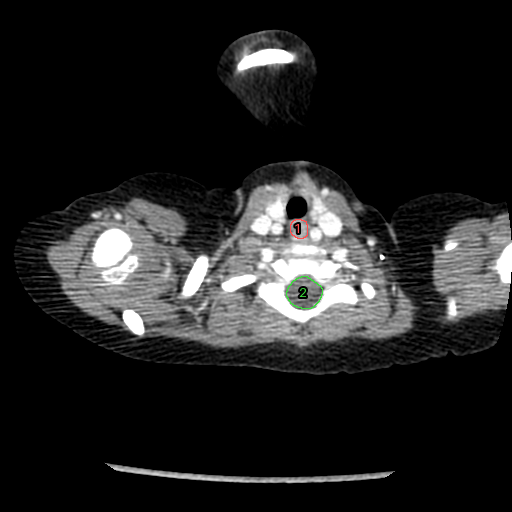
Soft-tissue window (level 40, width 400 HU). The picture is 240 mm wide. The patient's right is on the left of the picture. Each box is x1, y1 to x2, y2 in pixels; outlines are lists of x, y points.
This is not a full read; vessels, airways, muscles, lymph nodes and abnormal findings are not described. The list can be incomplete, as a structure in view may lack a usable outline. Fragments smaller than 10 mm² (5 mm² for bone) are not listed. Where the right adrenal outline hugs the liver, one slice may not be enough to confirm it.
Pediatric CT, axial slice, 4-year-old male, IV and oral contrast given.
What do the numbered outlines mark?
1: esophagus
2: spinal canal
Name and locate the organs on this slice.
Spinal canal: x1=286 y1=276 x2=322 y2=308
Esophagus: x1=290 y1=219 x2=307 y2=238
Skeleton: x1=92 y1=228 x2=137 y2=283; x1=123 y1=310 x2=144 y2=334; outline [201, 256, 207, 259, 208, 266, 205, 275, 199, 287, 191, 295, 185, 296, 182, 293, 183, 287, 194, 263]; x1=222 y1=274 x2=256 y2=291; outline [264, 49, 284, 50, 291, 54, 293, 58, 288, 62, 276, 62, 263, 65, 255, 65, 241, 70, 238, 69, 238, 64, 245, 56]; outline [292, 258, 308, 258, 320, 264, 321, 260, 340, 264, 335, 270, 335, 275, 331, 278, 329, 285, 343, 283, 350, 286, 356, 294, 357, 300, 354, 303, 333, 303, 303, 322, 284, 315, 268, 304, 259, 295, 258, 290, 262, 283, 276, 283, 281, 277, 271, 265, 274, 262, 282, 259, 287, 263] with a hole [304, 273, 311, 274, 320, 285, 327, 288, 319, 303, 309, 310, 299, 310, 292, 307, 283, 292, 283, 286, 286, 283, 296, 275]; x1=362 y1=282 x2=375 y2=298; x1=449 y1=300 x2=456 y2=315; x1=495 y1=244 x2=511 y2=283
Outer skin contour: outline [289, 154, 303, 156, 333, 171, 362, 199, 381, 210, 390, 210, 412, 198, 439, 192, 465, 194, 507, 210, 511, 231, 510, 303, 493, 342, 485, 349, 468, 355, 359, 373, 306, 374, 250, 367, 155, 363, 120, 355, 75, 333, 42, 310, 20, 281, 14, 262, 16, 239, 22, 228, 41, 214, 146, 173, 173, 173, 204, 184, 226, 186]; outline [263, 30, 280, 30, 297, 36, 315, 59, 316, 80, 309, 111, 302, 128, 291, 138, 280, 137, 264, 127, 225, 87, 218, 74, 220, 57, 231, 43]